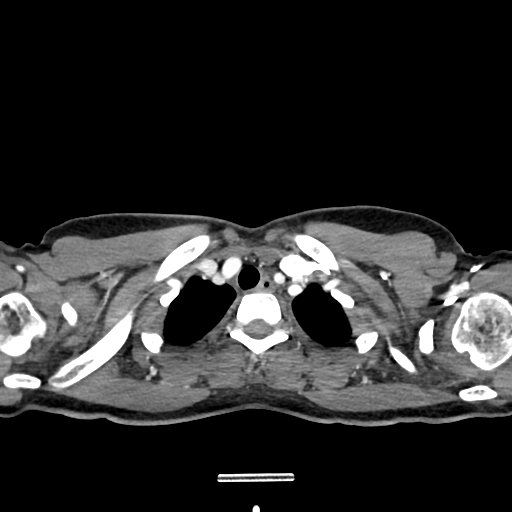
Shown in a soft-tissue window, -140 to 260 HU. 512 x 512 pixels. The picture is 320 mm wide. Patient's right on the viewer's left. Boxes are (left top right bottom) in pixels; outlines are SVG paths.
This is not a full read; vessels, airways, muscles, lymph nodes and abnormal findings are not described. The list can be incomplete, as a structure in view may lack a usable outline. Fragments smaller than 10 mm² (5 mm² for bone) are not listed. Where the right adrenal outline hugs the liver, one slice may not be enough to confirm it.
Axial CT image, 16 y, girl, with contrast.
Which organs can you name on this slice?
Vertebral canal, right lung, left lung and esophagus.
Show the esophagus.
At (254 274 275 293); area 1.2 cm².
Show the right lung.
Outline M192 278H199L214 286L227 285L235 295L219 320L200 337L187 343H176L165 334L166 319L170 305Z; area 11.6 cm².
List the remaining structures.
- Vertebral canal: (244 319 271 338)
- Left lung: (292 285 349 344); area 8.8 cm²
- Bone: (0 293 45 355); (4 374 39 387); outline M128 314L131 316V323L127 336L119 349L109 359L82 378L69 383L67 387L56 388L50 383V377L61 366H65L86 352Z; (62 303 76 323); (142 333 161 352); outline M197 236H205L208 239L207 246L201 253L172 273L170 278L158 279L156 275L162 263L168 255L185 242Z; (160 291 179 305); outline M235 329H240L246 335L258 340L265 338L278 330H281L286 334V338L270 346L260 353H256L231 335V332Z; (237 293 280 323); outline M298 236H310L322 243L332 253L335 258L337 263L336 268L331 269L323 263H318L312 260L306 252L297 244L296 238Z; (331 289 353 307); (357 332 377 352); (392 349 413 370); (420 321 433 352); outline M482 293L499 296L510 304L511 310L510 356L490 369H483L476 365L467 352L459 351L452 342V329L460 316L463 305L470 298Z; (460 386 495 399)
- Body surface (skin): outline M354 205L381 206L425 216L442 225L465 249L475 254L510 250V415L447 423L382 426L321 423L265 409H244L165 425H129L41 411L1 417V241L28 244L68 220L107 213L196 214L252 226L304 210Z